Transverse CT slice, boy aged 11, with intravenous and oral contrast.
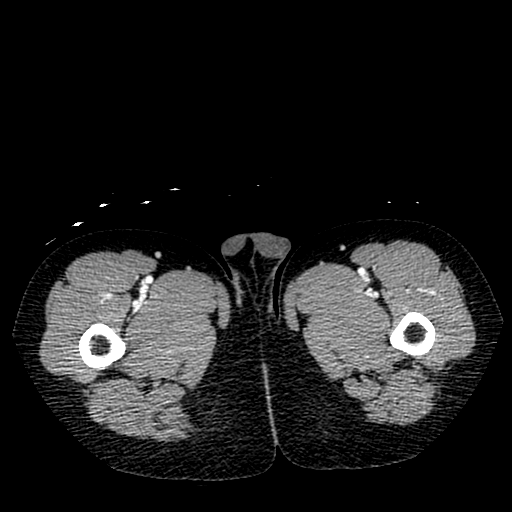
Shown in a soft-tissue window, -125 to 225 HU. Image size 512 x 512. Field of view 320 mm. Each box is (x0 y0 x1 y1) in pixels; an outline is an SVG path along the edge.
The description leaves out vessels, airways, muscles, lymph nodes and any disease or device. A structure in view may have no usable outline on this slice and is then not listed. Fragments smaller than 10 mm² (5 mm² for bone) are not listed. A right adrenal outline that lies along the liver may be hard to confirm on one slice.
Structures:
Gonads at (222 234 247 255); (251 233 289 257). Upper right femur: (79 322 126 368). Upper left femur: (390 311 435 355). The body surface (skin) is at outline M376 218L417 220L450 234L480 268L501 317L491 354L463 404L431 441L399 463L369 469L315 470L281 458L253 477L219 482L151 479L125 473L100 458L69 430L39 391L18 349L14 324L30 279L54 249L81 234L115 228L155 230L216 252L230 237L244 232H269L296 244L334 226Z.